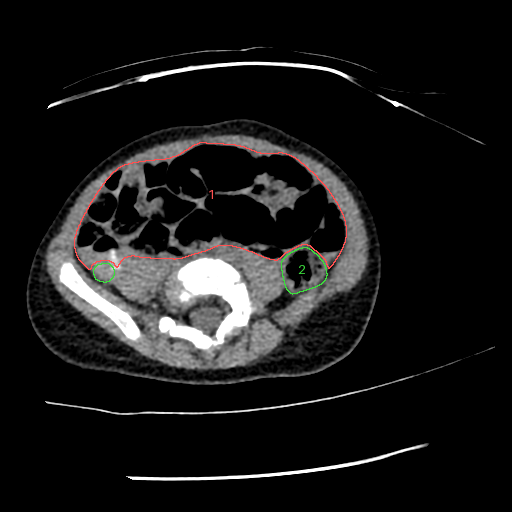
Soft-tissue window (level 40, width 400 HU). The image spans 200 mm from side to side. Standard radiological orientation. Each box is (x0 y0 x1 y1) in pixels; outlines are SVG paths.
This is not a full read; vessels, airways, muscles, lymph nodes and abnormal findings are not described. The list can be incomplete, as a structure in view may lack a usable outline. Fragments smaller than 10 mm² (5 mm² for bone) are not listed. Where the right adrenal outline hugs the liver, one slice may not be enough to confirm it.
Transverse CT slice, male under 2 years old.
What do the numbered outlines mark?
1: small intestine
2: large intestine
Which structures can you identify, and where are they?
Small intestine: outline M199 142L235 144L261 153H286L312 171L329 190L345 220V242L333 264L328 268L325 260L306 244L291 249L277 260L239 247L218 245L175 259L132 255L125 257L117 267L108 260H101L88 269L76 255L74 237L90 202L110 174L124 164L175 156Z; 37.8 cm²
Large intestine: (93 263 114 282); (281 247 327 294); 3.0 cm²
Bones: outline M65 263H70L82 280L98 295L122 311L126 312L137 327L139 336L135 339L127 337L112 319L63 283L60 280V271Z; outline M200 258L219 259L236 270L245 283L251 308L245 325L234 326L224 335L221 343L212 344L207 348L197 347L190 340L172 336L168 330L163 332L159 328L160 320L168 317L177 326L195 328L213 341L217 339L216 332L220 324L232 311L231 305L223 296L202 292L192 295L187 300L180 298L183 286L177 279V274L181 268Z
Skin surface: outline M232 120L268 124L308 144L341 168L363 195L377 229L381 269L373 310L357 344L342 359L314 373L223 385L174 383L88 371L57 357L34 329L26 292L36 251L68 197L84 178L115 152L147 134L176 126H204Z